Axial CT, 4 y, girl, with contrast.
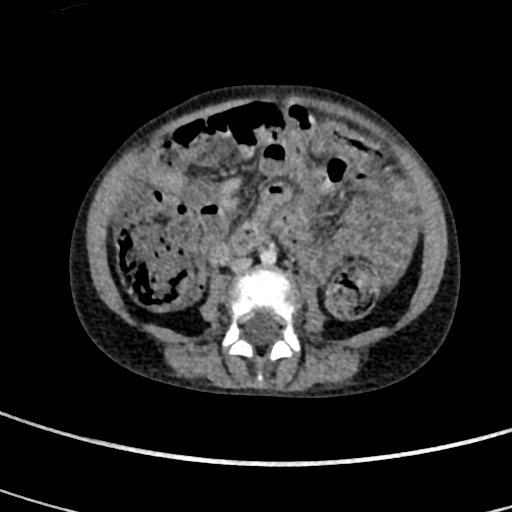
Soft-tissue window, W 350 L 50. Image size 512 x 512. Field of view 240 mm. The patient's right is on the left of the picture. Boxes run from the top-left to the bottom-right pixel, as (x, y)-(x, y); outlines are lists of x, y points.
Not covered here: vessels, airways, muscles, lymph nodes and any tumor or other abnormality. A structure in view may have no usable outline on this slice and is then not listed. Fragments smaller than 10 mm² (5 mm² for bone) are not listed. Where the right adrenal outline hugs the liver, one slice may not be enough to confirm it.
Structures:
Large intestine: outline (262, 98) (274, 100) (284, 112) (288, 125) (283, 137) (258, 146) (253, 156) (245, 161) (224, 165) (191, 163) (185, 170) (190, 181) (183, 197) (201, 229) (197, 250) (207, 273) (203, 295) (191, 307) (177, 312) (155, 312) (135, 305) (122, 286) (113, 238) (114, 212) (133, 173) (150, 149) (173, 129) (218, 110); outline (358, 260) (370, 262) (377, 270) (380, 279) (379, 296) (371, 310) (363, 317) (353, 321) (344, 321) (333, 315) (326, 307) (324, 302) (325, 291) (329, 280) (340, 267) (348, 262). The small intestine is at outline (288, 100) (307, 104) (375, 137) (392, 152) (407, 176) (416, 207) (415, 244) (405, 270) (383, 296) (382, 276) (373, 261) (349, 259) (322, 282) (308, 275) (274, 234) (242, 257) (227, 263) (211, 265) (200, 253) (204, 230) (185, 193) (193, 181) (191, 176) (227, 180) (240, 174) (238, 212) (241, 217) (248, 218) (258, 204) (258, 188) (267, 180) (259, 169) (261, 150) (268, 144) (285, 139) (289, 133) (290, 120) (284, 108). The skeleton is at outline (260, 271) (279, 275) (287, 282) (287, 288) (283, 292) (283, 301) (292, 307) (290, 313) (294, 320) (292, 332) (299, 347) (297, 350) (291, 347) (289, 356) (271, 358) (274, 345) (279, 341) (285, 341) (284, 332) (287, 326) (285, 318) (270, 305) (255, 304) (236, 320) (238, 337) (250, 346) (250, 356) (232, 354) (230, 353) (232, 346) (230, 344) (224, 345) (226, 335) (233, 324) (233, 305) (241, 296) (238, 285) (240, 280). The outer skin contour is at outline (260, 84) (328, 88) (368, 105) (399, 130) (421, 154) (449, 200) (456, 225) (460, 262) (459, 292) (451, 325) (441, 345) (420, 368) (378, 391) (337, 399) (303, 399) (210, 393) (169, 385) (130, 371) (107, 356) (87, 334) (76, 312) (69, 277) (74, 221) (88, 187) (112, 153) (141, 125) (194, 95) (227, 86).